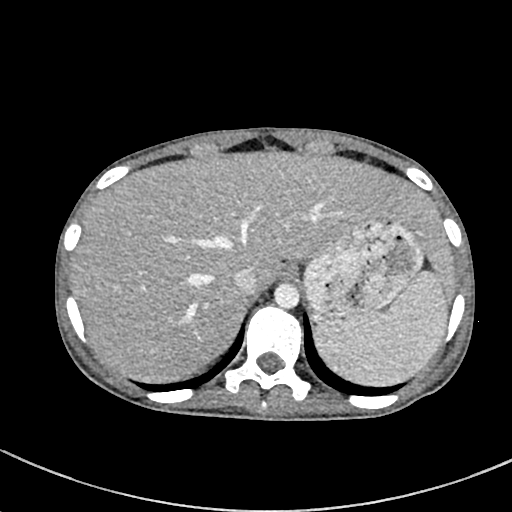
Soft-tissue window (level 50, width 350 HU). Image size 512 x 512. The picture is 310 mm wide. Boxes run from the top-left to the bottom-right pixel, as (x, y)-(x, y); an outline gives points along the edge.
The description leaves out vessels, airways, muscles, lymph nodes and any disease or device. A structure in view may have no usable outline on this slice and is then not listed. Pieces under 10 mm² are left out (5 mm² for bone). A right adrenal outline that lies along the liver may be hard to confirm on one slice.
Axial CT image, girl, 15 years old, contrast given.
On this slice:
- Liver: outline (246, 153) (336, 156) (367, 164) (420, 188) (437, 208) (449, 243) (454, 275) (453, 299) (448, 300) (417, 232) (394, 217) (371, 215) (338, 229) (304, 259) (286, 260) (277, 278) (247, 310) (228, 349) (209, 365) (188, 375) (159, 381) (128, 377) (115, 371) (90, 347) (82, 313) (68, 280) (69, 256) (81, 240) (82, 218) (90, 202) (108, 186) (146, 168) (195, 158)
- Right lung: outline (235, 346) (237, 346) (237, 349) (228, 361) (228, 363) (207, 380) (202, 381) (194, 386) (182, 387) (177, 389) (158, 390) (154, 388) (172, 384) (181, 384) (207, 374) (214, 367) (216, 367) (233, 350)
- Spinal canal: (258, 353)-(282, 372)
- Esophagus: (283, 262)-(299, 280)
- Stomach: outline (371, 217) (392, 218) (414, 231) (423, 249) (421, 268) (381, 311) (329, 320) (316, 317) (310, 312) (304, 293) (307, 259) (335, 233)
- Left lung: outline (306, 323) (308, 324) (309, 331) (311, 333) (311, 342) (313, 344) (315, 352) (330, 372) (342, 380) (350, 384) (354, 384) (356, 386) (361, 386) (364, 388) (385, 388) (388, 389) (388, 391) (380, 395) (357, 395) (355, 393) (341, 391) (329, 385) (321, 379) (310, 365) (306, 356) (306, 349) (304, 346) (304, 328)
- Spleen: outline (424, 270) (436, 275) (446, 309) (443, 340) (434, 355) (409, 379) (394, 385) (363, 385) (334, 372) (316, 348) (314, 331) (320, 326) (360, 314) (386, 311)
- Skeleton: (64, 224)-(80, 249); outline (68, 298) (72, 298) (76, 303) (83, 325) (83, 336) (85, 340) (83, 340) (77, 334) (68, 315) (66, 306); outline (116, 167) (125, 167) (127, 168) (127, 171) (123, 176) (109, 185) (103, 188) (98, 187) (97, 183) (100, 178) (106, 172); (148, 389)-(191, 403); outline (269, 306) (292, 316) (300, 328) (299, 351) (292, 369) (297, 377) (309, 384) (305, 396) (300, 400) (292, 395) (292, 388) (285, 383) (263, 388) (254, 379) (243, 379) (235, 392) (226, 387) (226, 373) (240, 368) (247, 359) (246, 335) (251, 319) (259, 310) with a hole (267, 351) (275, 352) (285, 362) (285, 367) (272, 375) (264, 373) (255, 362) (260, 354); (350, 395)-(397, 408); outline (411, 168) (415, 168) (421, 171) (430, 180) (432, 185) (430, 189) (424, 189) (408, 176) (408, 169); (443, 219)-(461, 245); outline (459, 295) (463, 298) (464, 301) (462, 315) (453, 334) (449, 339) (446, 339) (448, 335) (448, 326) (453, 304) (457, 296)
- Outer skin contour: outline (255, 127) (316, 128) (366, 138) (409, 157) (441, 187) (457, 212) (469, 243) (475, 308) (465, 355) (454, 374) (440, 388) (397, 411) (377, 417) (326, 421) (233, 419) (168, 413) (131, 403) (94, 383) (74, 362) (64, 345) (56, 319) (54, 265) (64, 225) (85, 189) (109, 165) (138, 150) (200, 132)